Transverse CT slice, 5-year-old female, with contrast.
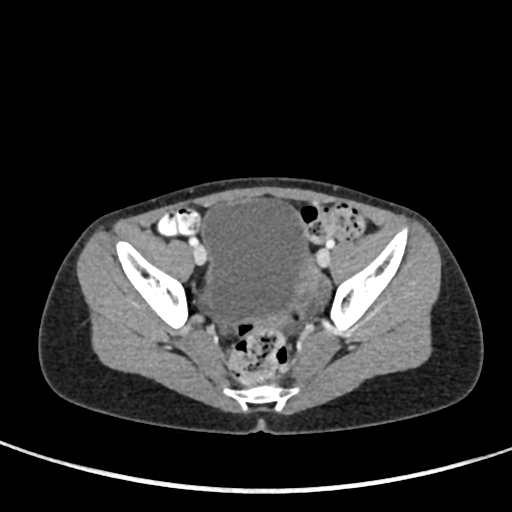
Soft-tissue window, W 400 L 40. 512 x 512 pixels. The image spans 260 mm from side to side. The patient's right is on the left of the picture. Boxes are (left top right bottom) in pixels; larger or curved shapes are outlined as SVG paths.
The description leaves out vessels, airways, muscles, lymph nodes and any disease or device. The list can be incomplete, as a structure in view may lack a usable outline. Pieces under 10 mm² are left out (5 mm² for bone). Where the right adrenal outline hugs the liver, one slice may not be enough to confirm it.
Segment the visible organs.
[{"structure": "large bowel", "location": ["(157 208 200 235)", "(288 308 301 324)", "(300 203 364 243)", "(300 272 311 293)"]},
{"structure": "bladder", "location": ["outline M254 198L281 200L295 209L307 241V259L300 273L297 295L287 308L252 319L225 320L213 313L208 302L211 260L201 233L202 221L215 206Z"]},
{"structure": "rectum", "location": ["outline M240 322H254L282 333L289 351V368L262 383L245 385L238 382L228 370V355L237 339L234 325Z"]},
{"structure": "uterus with cervix", "location": ["(255 316 288 326)"]},
{"structure": "gonads", "location": ["(198 288 207 311)", "(315 274 329 303)"]},
{"structure": "bone", "location": ["outline M120 241L127 242L147 262L180 283L184 291L187 307L186 320L180 327L174 328L162 319L130 281L117 253L116 246Z", "outline M261 386H271L274 388H279L280 391L278 394L280 397L287 396L291 393V390L294 388H296L297 391L286 399L280 410H277L275 408L278 403L275 400L262 402L246 401L244 403L246 409H244L234 397L224 392L226 388L236 393H239L243 390L244 391Z", "outline M404 229L406 230V242L395 273L365 311L349 327L344 330L338 329L331 317L337 289L346 280L367 267Z"]},
{"structure": "body surface (skin)", "location": ["outline M251 176L299 177L344 185L405 206L424 217L437 230L465 277L481 324L482 366L467 395L428 417L376 429L309 437L262 434L221 437L154 429L102 417L73 405L51 388L42 372L38 355L40 321L56 273L84 230L110 212L178 188Z"]}]